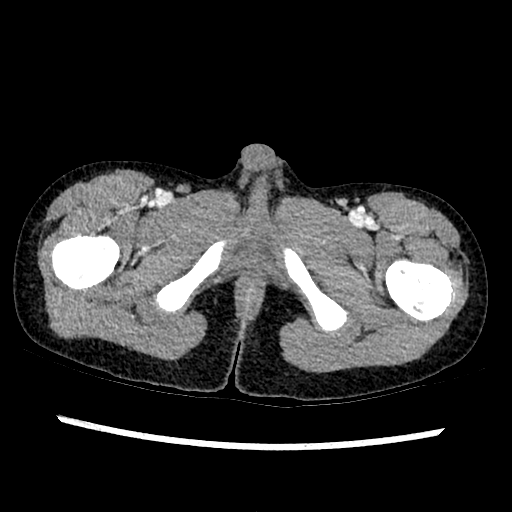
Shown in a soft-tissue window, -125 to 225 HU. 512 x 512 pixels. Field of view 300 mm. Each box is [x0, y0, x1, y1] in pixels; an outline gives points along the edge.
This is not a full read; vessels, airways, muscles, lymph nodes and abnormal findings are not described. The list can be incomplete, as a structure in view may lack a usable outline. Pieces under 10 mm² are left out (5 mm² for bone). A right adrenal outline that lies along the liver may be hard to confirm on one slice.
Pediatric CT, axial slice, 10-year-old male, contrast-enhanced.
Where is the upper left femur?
Outline 397,262 428,265 446,275 452,290 449,303 440,314 426,319 419,318 406,311 395,301 388,290 386,273 389,267; area 9.8 cm².
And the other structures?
Rectum: outline 245,279 254,280 257,287 256,298 250,306 244,306 240,302 240,289 242,282; area 1.4 cm²
Upper right femur: outline 78,237 108,238 118,248 118,255 111,272 103,279 85,287 74,287 62,280 56,273 53,261 54,251 60,243; area 9.1 cm²
Remaining bones: outline 221,241 223,242 223,245 217,267 194,288 182,306 173,311 168,311 160,307 157,301 157,294 165,286 184,276 212,245; outline 286,249 290,249 298,256 316,287 323,294 333,300 346,313 346,320 339,327 334,330 325,330 318,323 307,296 288,273 284,252
Body surface (skin): outline 255,144 273,150 298,176 314,186 357,182 409,186 441,198 459,213 479,245 487,276 485,318 475,343 464,357 432,377 396,389 347,399 295,401 252,397 230,387 196,393 119,379 55,355 26,333 14,303 16,247 32,206 58,178 80,166 109,160 151,162 213,177 229,170 241,153